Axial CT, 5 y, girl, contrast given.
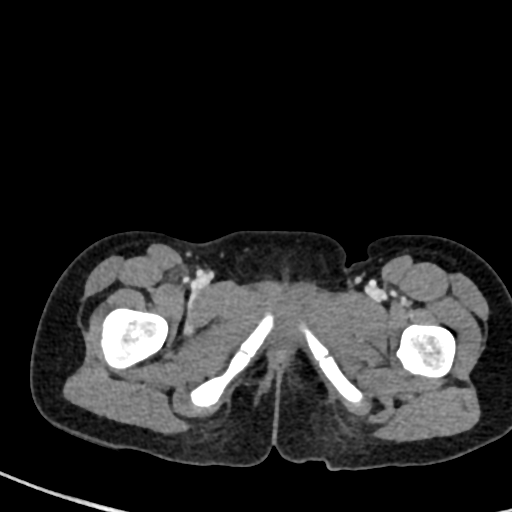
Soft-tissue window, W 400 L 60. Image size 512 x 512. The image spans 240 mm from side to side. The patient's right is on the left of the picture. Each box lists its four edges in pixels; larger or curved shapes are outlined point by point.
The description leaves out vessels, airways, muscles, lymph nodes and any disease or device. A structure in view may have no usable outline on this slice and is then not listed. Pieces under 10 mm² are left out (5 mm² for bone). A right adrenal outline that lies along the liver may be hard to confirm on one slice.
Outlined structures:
Right proximal femur: outline (115, 309) (129, 309) (161, 316) (167, 323) (167, 333) (159, 349) (126, 367) (116, 368) (110, 365) (104, 356) (101, 333) (104, 320); 6.7 cm²
Left proximal femur: outline (412, 325) (438, 326) (452, 334) (455, 350) (451, 366) (445, 375) (432, 377) (412, 373) (402, 364) (396, 353) (404, 330); 5.5 cm²
Other bones: outline (268, 315) (272, 317) (272, 326) (248, 362) (225, 385) (217, 401) (208, 406) (196, 405) (192, 401) (191, 393) (202, 384) (213, 378) (219, 377) (226, 372) (232, 359) (240, 350) (242, 344); outline (304, 330) (309, 331) (327, 350) (327, 354) (324, 356) (326, 358) (331, 357) (344, 377) (360, 392) (361, 398) (357, 402) (350, 401) (343, 396) (325, 374) (319, 364) (319, 361) (315, 358) (308, 344) (306, 333)
Skin surface: outline (245, 230) (315, 232) (333, 239) (352, 254) (359, 254) (374, 242) (389, 236) (430, 235) (457, 242) (479, 255) (510, 287) (510, 434) (436, 467) (341, 471) (273, 457) (246, 467) (191, 468) (166, 463) (143, 453) (96, 445) (56, 428) (43, 417) (30, 388) (32, 345) (54, 285) (82, 251) (102, 238) (127, 231) (153, 231) (187, 240) (208, 240)